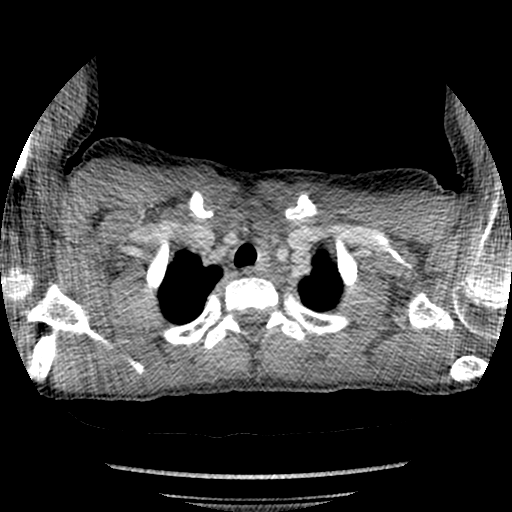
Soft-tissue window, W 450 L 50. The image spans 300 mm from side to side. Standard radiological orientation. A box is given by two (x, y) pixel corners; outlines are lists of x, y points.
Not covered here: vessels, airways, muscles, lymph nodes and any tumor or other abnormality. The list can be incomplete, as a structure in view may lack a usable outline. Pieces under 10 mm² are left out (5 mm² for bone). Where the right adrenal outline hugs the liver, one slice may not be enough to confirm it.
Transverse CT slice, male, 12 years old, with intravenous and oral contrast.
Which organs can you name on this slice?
Spinal canal, right lung, left lung and esophagus.
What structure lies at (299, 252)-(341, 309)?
Left lung.
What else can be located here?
Spinal canal: (238, 308)-(266, 335)
Right lung: outline (181, 251) (196, 256) (204, 268) (215, 266) (221, 274) (205, 296) (200, 312) (184, 323) (176, 323) (166, 316) (158, 296) (169, 266); about 9.9 cm² on this slice
Esophagus: (256, 258)-(271, 274)
Skeleton: (3, 269)-(32, 300); (15, 139)-(30, 175); outline (54, 284) (65, 296) (81, 306) (88, 317) (89, 328) (107, 343) (95, 339) (85, 332) (78, 333) (59, 329) (55, 338) (56, 355) (46, 375) (39, 379) (29, 373) (29, 362) (32, 359) (29, 356) (32, 355) (34, 347) (40, 339) (51, 335) (54, 329) (44, 321) (29, 321) (27, 312) (46, 297) (49, 288); (130, 361)-(143, 373); outline (161, 240) (165, 240) (167, 242) (168, 260) (161, 281) (156, 287) (152, 287) (150, 291) (146, 276) (150, 265) (162, 245); outline (212, 295) (215, 295) (219, 301) (220, 314) (215, 322) (206, 329) (201, 337) (196, 342) (193, 342) (188, 345) (185, 343) (173, 344) (168, 341) (164, 333) (172, 327) (184, 326) (198, 318) (205, 309) (209, 298); outline (195, 192) (198, 192) (203, 200) (202, 208) (204, 210) (210, 210) (212, 212) (210, 216) (201, 216) (191, 210) (189, 202); outline (229, 314) (231, 314) (232, 319) (237, 324) (239, 331) (236, 332) (230, 329) (226, 329) (225, 335) (221, 340) (209, 349) (204, 347) (205, 339) (208, 333); (225, 278)-(277, 310); outline (285, 302) (301, 305) (318, 314) (342, 316) (346, 319) (347, 323) (335, 332) (324, 332) (322, 334) (310, 332) (301, 324) (300, 327) (304, 333) (304, 336) (302, 340) (297, 340) (282, 331) (281, 327) (283, 325) (281, 323) (273, 326) (270, 330) (266, 327) (271, 314) (274, 311) (280, 312) (288, 320) (293, 322) (297, 320) (287, 313) (285, 309) (286, 306) (284, 304); (286, 194)-(313, 220); (338, 246)-(357, 289); (408, 293)-(453, 329); (450, 356)-(486, 380); outline (498, 194) (505, 201) (511, 245) (508, 291) (498, 340) (478, 334) (467, 326) (452, 303) (452, 299) (459, 295) (456, 290) (458, 285) (466, 277) (468, 265) (476, 255) (481, 236) (488, 225) (492, 198)
Outer skin contour: outline (84, 68) (92, 68) (97, 77) (95, 131) (99, 136) (129, 138) (168, 152) (243, 170) (295, 168) (347, 173) (416, 168) (445, 185) (452, 185) (457, 180) (457, 171) (446, 136) (444, 112) (450, 100) (458, 102) (487, 147) (510, 212) (510, 300) (501, 323) (502, 331) (497, 337) (499, 340) (495, 342) (479, 379) (471, 387) (449, 395) (367, 389) (322, 393) (233, 391) (145, 401) (108, 401) (56, 399) (44, 394) (22, 360) (1, 299) (1, 212) (16, 164) (36, 124) (67, 83)